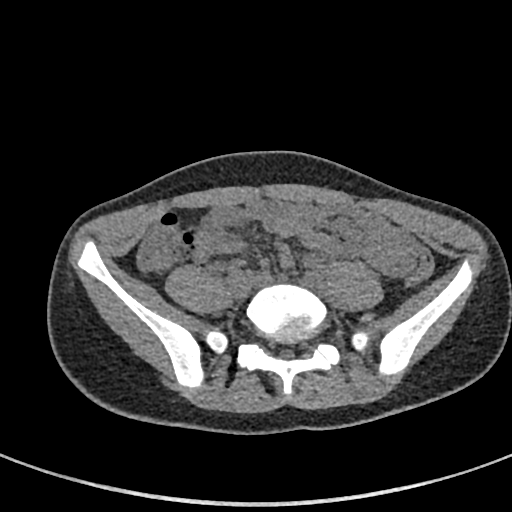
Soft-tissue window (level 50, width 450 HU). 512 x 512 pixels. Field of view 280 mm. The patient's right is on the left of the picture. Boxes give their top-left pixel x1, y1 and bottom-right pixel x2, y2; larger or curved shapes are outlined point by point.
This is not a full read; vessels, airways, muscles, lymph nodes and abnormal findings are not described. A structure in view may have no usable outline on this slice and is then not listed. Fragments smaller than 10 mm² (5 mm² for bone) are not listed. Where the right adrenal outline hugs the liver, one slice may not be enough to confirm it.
Transverse CT slice, 13 y, girl.
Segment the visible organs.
- Small bowel: outline [255, 199, 346, 204, 377, 214, 405, 229, 419, 241, 415, 264, 401, 277, 389, 276, 356, 257, 339, 257, 305, 267, 302, 260, 307, 252, 291, 238, 288, 246, 296, 264, 283, 269, 275, 237, 253, 220, 237, 230, 245, 243, 243, 247, 205, 262, 196, 262, 199, 244, 212, 224, 211, 210]; outline [232, 257, 238, 257, 245, 260, 247, 262, 245, 269, 247, 271, 254, 271, 262, 277, 261, 281, 257, 286, 248, 288, 236, 285, 222, 279, 206, 268, 206, 266, 209, 264, 220, 262]; area 34.7 cm²
- Large bowel: outline [166, 212, 177, 214, 181, 227, 194, 224, 204, 215, 208, 216, 209, 225, 200, 236, 193, 256, 189, 261, 160, 273, 144, 275, 138, 270, 136, 264, 139, 243, 153, 222]; outline [423, 246, 427, 247, 433, 256, 433, 272, 430, 277, 420, 285, 414, 287, 407, 287, 405, 285, 405, 282, 416, 268, 420, 252]; area 11.0 cm²
- Bone: outline [88, 242, 94, 244, 106, 269, 126, 293, 145, 308, 189, 332, 200, 353, 202, 378, 198, 386, 190, 387, 178, 381, 171, 358, 153, 330, 105, 283, 78, 265]; x1=207 y1=332 x2=226 y2=352; outline [243, 344, 254, 344, 266, 355, 285, 361, 309, 359, 313, 356, 314, 351, 319, 345, 331, 345, 337, 350, 339, 358, 337, 362, 331, 364, 328, 369, 313, 368, 299, 371, 291, 380, 291, 392, 285, 393, 283, 389, 283, 380, 276, 372, 257, 367, 248, 369, 246, 366, 242, 366, 239, 363, 238, 350]; outline [276, 285, 296, 286, 313, 294, 325, 307, 325, 315, 322, 320, 316, 326, 306, 329, 305, 327, 310, 323, 310, 318, 308, 316, 299, 316, 292, 318, 275, 333, 269, 334, 261, 330, 248, 316, 247, 309, 261, 290]; x1=353 y1=333 x2=367 y2=349; outline [465, 261, 471, 271, 471, 278, 466, 288, 427, 328, 414, 347, 407, 364, 401, 370, 389, 374, 381, 372, 382, 353, 380, 345, 385, 336, 436, 298, 456, 276]
- Body surface (skin): outline [264, 150, 319, 156, 396, 188, 459, 208, 482, 222, 494, 235, 509, 262, 511, 276, 510, 340, 490, 369, 451, 395, 381, 419, 338, 429, 264, 435, 226, 434, 147, 423, 113, 413, 81, 393, 54, 356, 46, 319, 52, 267, 60, 243, 73, 222, 90, 208, 188, 164, 223, 154]